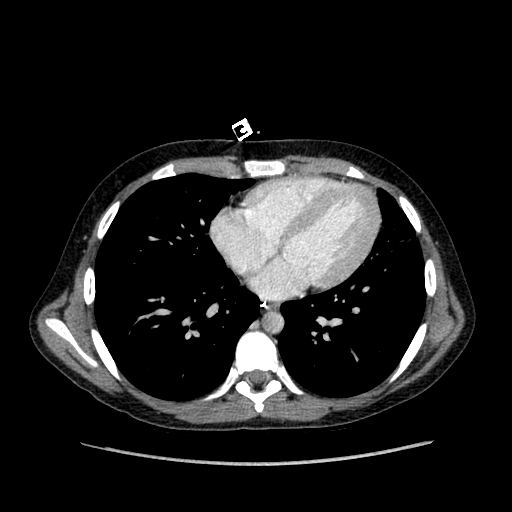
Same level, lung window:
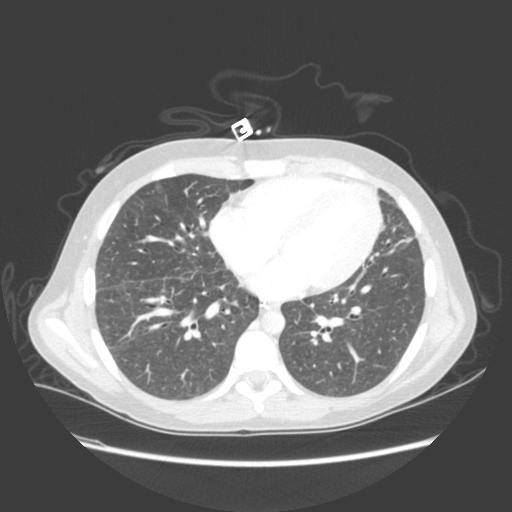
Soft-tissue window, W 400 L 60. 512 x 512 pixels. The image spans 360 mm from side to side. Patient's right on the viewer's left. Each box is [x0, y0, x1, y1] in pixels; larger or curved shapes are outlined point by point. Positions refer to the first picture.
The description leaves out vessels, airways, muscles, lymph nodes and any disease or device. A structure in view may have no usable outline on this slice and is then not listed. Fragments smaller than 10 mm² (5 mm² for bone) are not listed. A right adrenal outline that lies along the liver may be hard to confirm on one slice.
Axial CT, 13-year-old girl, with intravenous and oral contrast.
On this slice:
Spinal canal: [248, 370, 265, 386]
Right lung: outline 189,173 253,181 250,186 229,196 209,222 206,234 239,285 257,297 259,312 238,338 229,370 219,384 191,399 162,399 141,390 121,372 100,333 94,312 95,262 120,207 135,191 154,180 with a hole 214,302 219,304 218,312 207,318 205,311 with a hole 157,307 165,307 171,313 140,317 with a hole 188,315 193,320 191,327 200,335 187,340 184,337 187,328 181,325 181,321
Left lung: outline 379,190 395,201 419,244 425,291 423,313 399,361 380,382 353,395 321,395 299,383 284,364 278,339 286,320 280,308 285,302 335,288 363,266 367,258 373,258 372,248 385,227 with a hole 365,285 369,285 370,289 362,293 361,289 with a hole 355,305 360,307 359,314 350,312 with a hole 317,315 341,317 344,322 340,326 323,329 314,321 with a hole 312,330 320,331 316,344 311,341 with a hole 325,330 330,333 329,342 321,338 with a hole 350,347 360,358 357,362 349,351
Heart: outline 302,173 342,176 368,185 379,205 379,229 368,254 339,283 304,297 266,296 247,287 232,270 211,238 210,223 229,201 245,190 271,178
Esophagus: [259, 300, 272, 312]
Skeleton: outline 50,319 56,319 65,325 80,349 96,363 94,366 85,360 65,338 59,335 46,323 46,320; [83, 269, 94, 303]; outline 93,330 99,334 111,356 118,377 114,376 110,372 97,352 92,339 91,333; outline 117,202 118,207 115,215 104,234 101,237 99,237 97,234 99,223 106,212; [153, 164, 175, 179]; outline 249,332 263,333 273,343 276,350 277,365 283,367 294,386 300,392 299,393 293,392 277,373 271,369 261,370 256,368 239,373 225,392 216,397 211,397 224,385 231,369 234,368 236,370 238,368 236,365 236,349 241,338; outline 272,380 278,381 281,387 276,392 269,395 262,402 263,408 260,412 257,411 254,407 255,404 253,401 243,394 241,394 236,389 236,385 239,382 244,381 249,386 249,389 252,393 260,393 265,390 266,386; [245, 161, 284, 176]; [347, 167, 362, 177]; outline 423,325 425,325 425,333 418,350 406,367 394,379 392,379 392,377 400,367 402,358 417,331; outline 401,197 404,198 415,210 420,221 420,229 418,231 413,226 402,208 399,200; [425, 260, 436, 294]
Outer skin contour: outline 230,137 242,143 259,138 332,140 353,144 396,165 425,193 445,225 457,253 473,301 475,319 471,336 462,352 422,393 371,417 333,427 185,431 150,425 104,405 41,354 30,334 30,315 58,264 80,211 94,189 119,165 150,148 181,140